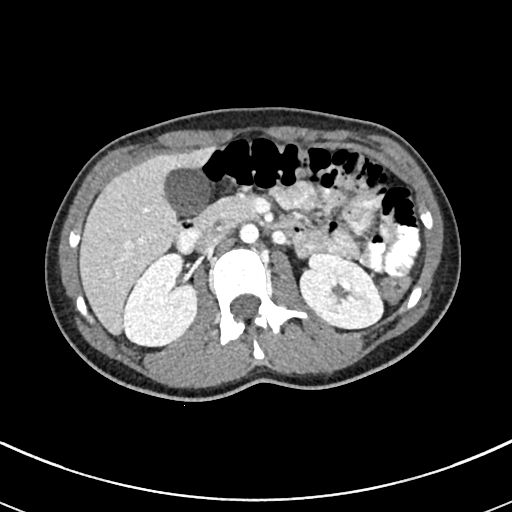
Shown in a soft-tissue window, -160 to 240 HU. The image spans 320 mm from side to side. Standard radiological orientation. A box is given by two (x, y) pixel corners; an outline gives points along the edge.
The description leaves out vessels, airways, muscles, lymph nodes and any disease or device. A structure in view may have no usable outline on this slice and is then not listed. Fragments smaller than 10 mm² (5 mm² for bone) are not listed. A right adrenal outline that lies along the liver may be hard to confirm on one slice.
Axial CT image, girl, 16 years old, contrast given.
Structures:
- Spinal canal: (230, 294)-(260, 320)
- Liver: outline (212, 146) (215, 148) (200, 167) (176, 167) (165, 174) (163, 194) (176, 215) (171, 243) (130, 288) (122, 305) (123, 328) (118, 335) (111, 334) (93, 311) (80, 276) (81, 241) (94, 203) (108, 183) (146, 160)
- Gallbladder: (165, 168)-(212, 216)
- Pancreas: outline (244, 194) (251, 194) (255, 196) (253, 200) (253, 209) (260, 218) (257, 221) (245, 221) (240, 223) (223, 237) (212, 237) (211, 234) (216, 226) (214, 219) (209, 213) (203, 211) (208, 206) (223, 197)
- Duodenum: (174, 214)-(214, 254); (265, 219)-(305, 239)
- Small intestine: outline (351, 151) (377, 161) (386, 168) (394, 184) (407, 186) (413, 191) (420, 247) (407, 275) (393, 277) (377, 273) (348, 255) (327, 251) (314, 251) (301, 259) (290, 242) (304, 240) (307, 228) (320, 228) (326, 222) (324, 211) (321, 208) (313, 208) (308, 213) (297, 208) (284, 210) (268, 191) (277, 184) (290, 187) (298, 180) (318, 184) (321, 179) (319, 172) (331, 166) (342, 166) with a hole (335, 205) (342, 206) (343, 218) (358, 236) (371, 225) (374, 213) (378, 209) (381, 211) (380, 230) (371, 237) (362, 253) (345, 228) (338, 221) (329, 219) (330, 210)
- Large intestine: outline (248, 137) (264, 137) (278, 143) (295, 142) (303, 147) (329, 150) (343, 148) (348, 151) (348, 155) (343, 164) (332, 164) (321, 169) (317, 174) (317, 183) (309, 179) (298, 179) (289, 186) (276, 183) (263, 190) (253, 185) (236, 185) (227, 177) (216, 182) (210, 180) (202, 167) (216, 148); (378, 276)-(412, 304)
- Right kidney: outline (167, 254) (179, 254) (183, 258) (183, 266) (171, 289) (183, 284) (191, 285) (197, 299) (196, 314) (188, 328) (173, 341) (159, 346) (140, 345) (126, 335) (124, 309) (143, 274) (154, 262)
- Left kidney: outline (317, 252) (349, 260) (368, 275) (383, 304) (381, 317) (375, 323) (360, 329) (342, 328) (320, 317) (307, 304) (301, 292) (300, 278) (310, 268) (309, 258)
- Skeleton: (70, 232)-(79, 246); (77, 297)-(86, 314); outline (236, 249) (255, 251) (259, 256) (264, 269) (265, 297) (269, 301) (287, 310) (304, 312) (306, 317) (288, 318) (275, 333) (267, 322) (265, 327) (255, 322) (256, 318) (261, 316) (258, 312) (261, 299) (252, 293) (240, 293) (232, 299) (229, 309) (234, 321) (241, 322) (244, 328) (235, 339) (222, 344) (220, 341) (221, 310) (213, 288) (213, 272) (221, 257); (253, 341)-(263, 359); (407, 288)-(421, 307); (421, 212)-(431, 227)
- Outer skin contour: outline (260, 106) (301, 108) (366, 120) (393, 131) (415, 150) (440, 184) (457, 225) (461, 264) (449, 306) (427, 336) (404, 357) (379, 371) (335, 387) (298, 389) (261, 383) (218, 399) (180, 401) (142, 393) (112, 381) (89, 365) (67, 341) (48, 300) (44, 278) (46, 245) (64, 196) (84, 165) (99, 150) (125, 134) (197, 112)